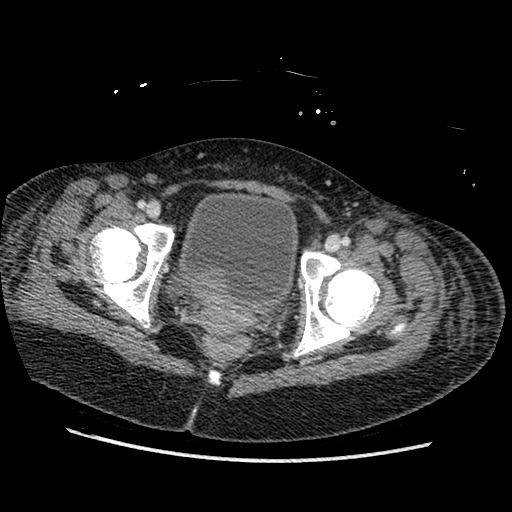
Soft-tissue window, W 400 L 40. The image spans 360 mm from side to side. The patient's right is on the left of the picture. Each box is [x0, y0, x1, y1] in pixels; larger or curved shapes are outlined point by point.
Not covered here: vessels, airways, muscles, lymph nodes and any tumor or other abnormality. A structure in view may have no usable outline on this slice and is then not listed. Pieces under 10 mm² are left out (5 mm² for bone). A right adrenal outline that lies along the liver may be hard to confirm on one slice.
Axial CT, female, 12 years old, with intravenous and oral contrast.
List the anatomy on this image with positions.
| Label | Position |
|---|---|
| Urinary bladder | outline 219,195 266,198 281,202 290,209 295,225 293,275 289,289 276,303 266,307 243,305 233,297 225,270 195,272 184,267 188,237 196,213 205,200 |
| Rectum | outline 207,334 224,339 235,335 243,334 251,339 252,345 247,352 236,359 223,363 215,362 212,361 202,349 201,340 203,336 |
| Uterus and cervix | outline 210,273 220,273 226,281 227,292 233,303 238,307 250,310 252,313 250,321 232,333 212,333 206,330 202,324 200,311 201,301 194,293 192,284 196,278 |
| Gonad (ovary) | outline 176,274 179,277 180,289 174,299 169,302 167,296 167,287 172,277 |
| Right femoral head | outline 107,228 118,228 128,231 137,241 140,250 137,270 126,280 115,284 105,283 95,278 89,272 86,261 86,253 91,240 97,233 |
| Left femoral head | outline 352,270 359,270 368,274 379,288 379,297 372,313 366,321 357,326 347,326 339,323 328,312 325,305 327,288 330,282 336,276; outline 402,319 407,320 407,327 400,336 394,338 390,335 389,331 396,322 |
| Other bones | outline 146,223 170,228 173,233 170,249 163,258 149,293 148,322 135,318 103,290 106,284 115,285 125,281 134,281 143,273 147,261 148,245 139,238 134,228; [210, 371, 219, 383]; outline 306,252 321,253 339,262 339,268 332,274 325,275 321,281 318,290 318,309 330,320 334,320 350,329 346,338 295,355 305,328 306,300 304,285 306,281 301,273 301,257 |
| Skin surface | outline 211,138 249,138 297,150 331,166 376,196 465,235 490,263 503,293 503,319 493,349 483,366 445,397 385,425 343,437 276,445 219,443 139,427 82,407 35,380 20,354 1,296 1,216 11,193 34,176 53,168 92,162 127,162 |